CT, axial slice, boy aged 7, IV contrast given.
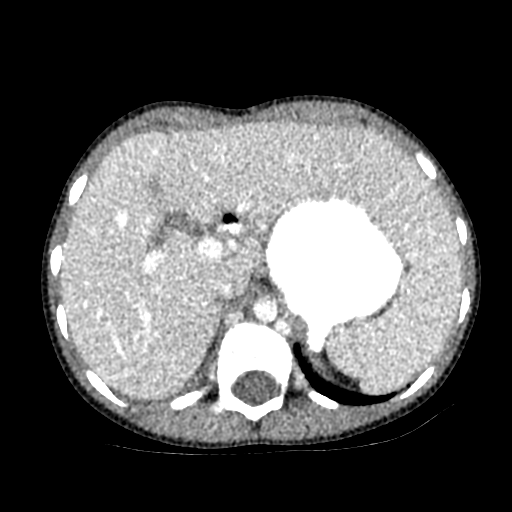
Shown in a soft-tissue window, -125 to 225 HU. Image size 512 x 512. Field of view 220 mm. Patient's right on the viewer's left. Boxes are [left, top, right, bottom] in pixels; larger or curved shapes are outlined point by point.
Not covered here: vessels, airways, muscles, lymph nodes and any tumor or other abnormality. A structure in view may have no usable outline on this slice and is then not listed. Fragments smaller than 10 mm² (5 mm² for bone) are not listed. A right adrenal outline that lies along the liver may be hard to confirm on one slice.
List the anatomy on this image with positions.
The vertebral canal is at [237, 371, 272, 403]. Left lung at outline 303,364 313,375 337,390 349,392 359,396 364,396 366,398 382,399 375,400 369,403 344,403 336,399 333,399 321,393 310,382 303,368; area 1.4 cm². Liver: outline 260,119 360,126 383,135 402,149 427,176 449,212 460,252 461,290 435,275 407,265 378,221 356,200 335,195 305,199 285,208 270,225 260,262 248,288 228,300 217,312 205,356 178,391 157,400 140,400 114,389 76,351 62,290 66,240 92,174 111,148 134,134 217,128 with a hole 151,173 157,174 161,182 159,195 154,201 149,199 146,188 146,180 with a hole 225,209 233,209 243,216 248,230 242,238 220,236 214,231 215,222; area 108.8 cm². Gallbladder: [148, 176, 158, 199]. Spleen at outline 411,269 456,291 458,305 449,335 439,356 403,386 385,393 365,393 353,377 334,366 326,353 326,341 336,328 376,318 398,295; area 17.7 cm². The stomach is at outline 326,198 346,199 361,207 397,252 402,273 395,292 382,307 366,316 333,326 327,332 321,351 315,353 307,344 307,323 287,308 284,298 271,281 266,247 274,224 285,211 304,202; area 25.5 cm². Duodenum at [216, 211, 245, 236]; area 1.1 cm². Right adrenal: [213, 316, 220, 338]. Left adrenal at [311, 357, 326, 370]. The bone is at [50, 247, 62, 272]; [56, 306, 66, 334]; [70, 176, 86, 202]; outline 89,372 96,375 121,403 118,404 112,401 98,391 88,379 87,375; [172, 392, 199, 409]; outline 238,323 261,325 275,331 285,340 291,355 291,368 285,385 262,369 245,371 231,384 232,394 250,406 258,406 281,397 281,405 277,409 256,419 250,419 236,410 216,409 220,398 218,383 220,347 227,332; [310, 392, 335, 408]; outline 429,368 432,369 432,373 429,378 415,391 405,396 405,392; [417, 155, 435, 177]; [456, 220, 466, 241]; [460, 291, 469, 317]. Body surface (skin): outline 295,95 343,97 381,110 422,141 453,183 471,220 480,261 477,312 455,365 440,387 414,410 375,429 334,442 196,449 159,443 121,427 97,411 74,388 58,360 44,316 41,293 44,245 68,177 102,131 139,107 162,101 242,107.